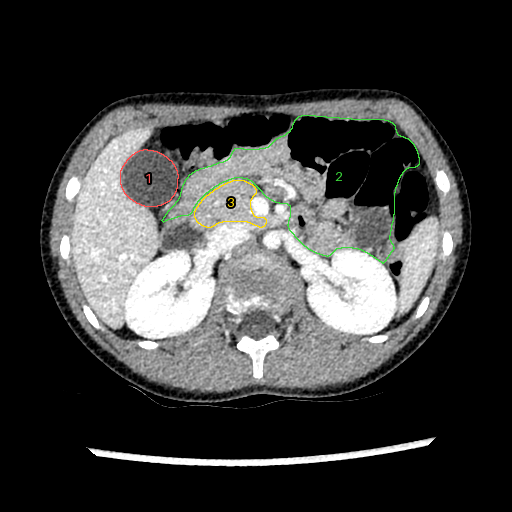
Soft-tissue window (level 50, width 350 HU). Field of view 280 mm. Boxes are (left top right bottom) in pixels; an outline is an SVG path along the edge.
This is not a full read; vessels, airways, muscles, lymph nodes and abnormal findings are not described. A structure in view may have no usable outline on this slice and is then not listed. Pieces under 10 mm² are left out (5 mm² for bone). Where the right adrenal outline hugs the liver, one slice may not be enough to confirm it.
Transverse CT slice, male, 9 years old, contrast-enhanced.
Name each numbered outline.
1: gallbladder
2: small bowel
3: pancreas
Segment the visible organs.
The vertebral canal is at (239 308 275 340). Liver: outline M138 128H148L149 133L121 164L117 182L129 201L152 215L157 243L152 256L127 287L121 325L112 328L93 310L78 280L72 252L73 218L80 188L97 155L119 135Z; area 30.4 cm². Gallbladder: outline M143 149L163 154L172 161L177 170L176 191L169 201L161 205L144 206L136 203L124 193L120 184L122 166L132 154Z; area 8.0 cm². Spleen at outline M431 216L435 218L438 225V245L435 259L427 280L416 300L404 313L399 315L397 306L406 248L416 230Z; area 6.9 cm². The pancreas is at (194 180 266 227); area 6.7 cm². The duodenum is at (159 216 209 253); area 4.3 cm². The small bowel is at outline M301 115L388 120L395 125L399 135L414 144L419 164L407 168L395 188L389 236L394 248L383 263L357 248H337L328 256L308 249L288 228L290 206L269 199L250 180L241 177L215 186L197 202L190 214L161 220L178 199L189 174L226 160L234 148L267 147L288 132L294 120Z; area 57.5 cm². The large bowel is at outline M274 112H284L292 116L291 124L284 133L261 147L236 146L224 159L194 170L185 168L174 153L158 142V134L165 124L177 125L206 120L223 122L245 113Z; outline M410 169H420L427 176L430 190V211L428 216L415 227L406 242L398 282L390 273L387 263L396 247L392 241L396 193L402 176Z; area 21.3 cm². Right kidney at outline M175 251L188 255L194 272L215 280L209 309L199 324L184 333L162 338L144 337L132 331L125 321L128 291L137 275L152 261Z; area 17.3 cm². The left kidney is at outline M343 249L357 250L373 258L385 268L391 279L396 298L395 310L387 324L375 333L359 335L338 329L319 316L308 302L307 287L314 282L332 286L345 300L354 295L352 281L330 262L334 254Z; area 14.9 cm². The bone is at (59 236 70 258); (65 177 80 199); (83 305 99 327); (138 340 157 349); (228 295 240 313); outline M269 335H272L275 338L278 343V346L274 350H268L265 353L263 358L262 375L261 377L257 378L253 375V363L251 356L248 353L239 350L237 344L244 336L255 341H258Z; (243 297 259 306); (369 335 387 342); (416 297 429 317); (436 171 449 192); (442 232 452 255). The body surface (skin) is at outline M330 88L381 89L405 96L431 121L457 162L469 202L470 244L457 291L437 326L392 371L361 389L343 395L304 400L254 395L220 403L194 404L152 395L128 383L75 335L56 304L44 272L40 248L44 202L56 168L72 141L101 110L129 96L159 92L262 95Z.